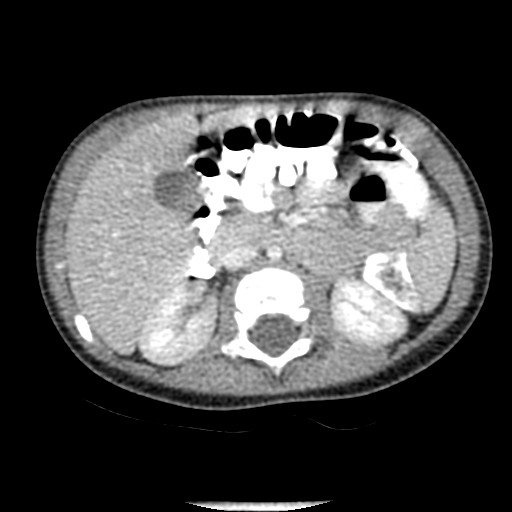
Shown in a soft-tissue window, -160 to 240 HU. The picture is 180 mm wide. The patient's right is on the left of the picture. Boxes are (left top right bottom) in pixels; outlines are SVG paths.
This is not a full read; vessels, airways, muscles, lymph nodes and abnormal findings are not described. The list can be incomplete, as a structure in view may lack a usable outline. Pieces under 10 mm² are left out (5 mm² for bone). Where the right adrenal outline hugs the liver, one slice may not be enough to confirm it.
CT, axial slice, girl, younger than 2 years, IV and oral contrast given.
Structures:
Liver at outline M186 114L197 119L198 133L187 144L179 162L158 173L151 183L153 201L162 209L183 217V231L188 239L184 274L177 283L153 298L139 320L133 349L120 354L99 335L75 298L65 253L68 214L82 180L104 152L144 126Z. The right kidney is at outline M187 281H204L217 297L218 310L213 334L208 343L188 361L172 366L158 365L145 358L139 350L138 338L142 322L151 306L165 291Z. Gallbladder at (154 168 203 212). Large bowel: outline M298 110L328 111L369 120L397 136L411 150L415 160L410 163L398 155L363 143L345 142L332 155L329 175L320 180H302L289 187L243 175L239 180L238 197L213 236L212 257L216 273L209 278L190 275L191 217L206 196L204 182L186 162L190 146L203 134L248 120Z; (364 251 420 312). The duodenum is at outline M244 224L292 228L324 236L348 249L356 259L355 264L349 273L328 275L306 263L289 248L276 243H240L225 249L218 248L220 234L226 226Z. Small bowel at (242 177 271 214); outline M349 145L370 148L398 158L426 182L429 207L417 221L384 226H368L360 222L334 169L338 150Z. Vertebral canal at (250 317 297 354). The left kidney is at outline M343 278L362 280L389 299L407 319L405 333L386 345L369 350L360 349L341 336L334 326L331 298L336 282Z. Spleen at outline M434 198L443 203L451 217L455 256L449 282L443 295L433 309L424 311L418 288L410 271L407 248L413 244L419 234L422 220Z. The bone is at (75 314 91 341); outline M264 268L287 271L295 275L303 288L301 292L303 303L299 306L309 310L307 317L301 321H296L284 313H263L244 331L246 338L270 358L279 357L299 339L309 340L305 353L293 357L280 366L240 354L233 356L222 350L223 345L237 339L241 333L234 317L239 311L234 296L240 281L247 274Z. Body surface (skin) at outline M336 92L381 96L420 112L454 145L479 187L490 224L491 271L481 307L458 342L422 371L373 393L239 410L192 409L143 397L112 384L84 365L67 346L48 313L35 259L37 222L44 192L58 160L71 141L103 114L147 98L187 94L302 95Z.